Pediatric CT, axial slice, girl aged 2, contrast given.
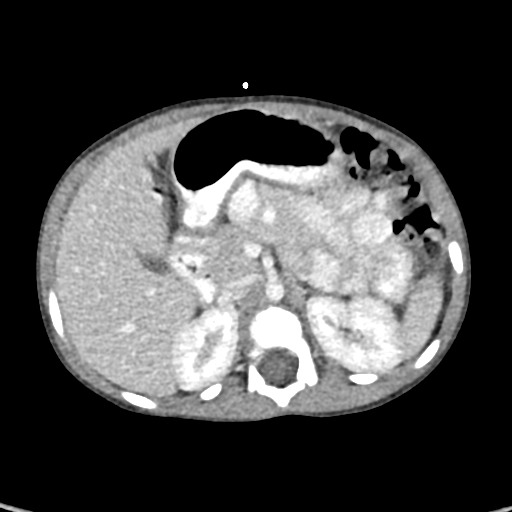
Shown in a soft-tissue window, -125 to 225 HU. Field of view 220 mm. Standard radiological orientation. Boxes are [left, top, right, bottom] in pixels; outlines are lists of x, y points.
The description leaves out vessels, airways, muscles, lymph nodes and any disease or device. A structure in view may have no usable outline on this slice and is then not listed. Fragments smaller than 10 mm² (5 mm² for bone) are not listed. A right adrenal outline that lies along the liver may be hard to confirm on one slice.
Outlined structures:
Liver: outline 193,117 198,117 167,147 147,158 153,178 151,191 165,219 165,253 160,256 137,246 134,257 148,274 174,276 184,283 191,291 195,308 174,328 168,341 167,359 175,391 167,394 141,393 107,378 75,349 58,298 56,244 60,226 74,196 102,158 139,134. Gallbladder: [137, 249, 170, 275]. Large intestine: outline 155,154 157,154 159,158 159,164 163,180 168,192 168,202 165,207 163,207 160,204 153,190 153,183 155,177 150,167 149,158; outline 347,123 377,133 403,154 445,228 446,253 441,267 432,268 416,278 411,249 398,241 391,229 391,215 399,197 397,191 393,188 370,190 365,183 346,172 338,131. Duodenum: outline 179,230 215,233 209,251 208,267 217,280 218,289 215,299 209,305 202,306 198,303 192,288 173,271 167,262 168,244 172,236. Stomach: outline 240,106 293,114 323,127 337,141 342,168 331,181 310,187 244,176 234,187 213,228 185,227 178,220 182,202 170,168 172,148 177,139 199,120. Right kidney: outline 220,305 233,306 238,314 238,339 231,366 221,378 207,386 196,390 182,389 173,376 170,364 172,337 185,321 199,312. Pancreas at [211, 224, 260, 279]. The small intestine is at outline 342,176 369,192 395,192 396,198 387,221 389,233 409,251 413,272 411,288 403,305 366,291 332,293 320,289 284,269 275,252 262,243 257,233 224,219 230,200 244,179 309,191 324,188. Spinal canal at [259, 349, 297, 384]. Left kidney at outline 314,295 332,295 344,302 358,295 385,300 397,319 403,350 401,362 386,372 361,373 347,369 329,357 318,344 306,315 306,302. Spleen: [400, 269, 443, 360]. The bones are at [49, 292, 62, 335]; [122, 392, 155, 408]; [201, 383, 221, 399]; outline 271,306 290,312 297,318 301,329 300,336 309,349 317,377 313,385 306,383 289,399 285,406 279,405 272,398 257,390 250,391 248,388 251,365 268,386 283,389 298,380 299,358 287,347 267,347 257,355 251,355 255,348 255,341 250,329 252,323 258,313; [350, 373, 376, 384]; [415, 340, 439, 367]; [448, 241, 462, 273]. The skin surface is at outline 272,95 324,100 373,118 410,138 436,165 458,206 470,254 469,300 453,343 436,367 408,391 377,407 346,415 216,422 145,415 111,403 68,371 54,351 42,320 36,287 36,248 40,223 52,190 68,166 87,147 138,116 187,100.